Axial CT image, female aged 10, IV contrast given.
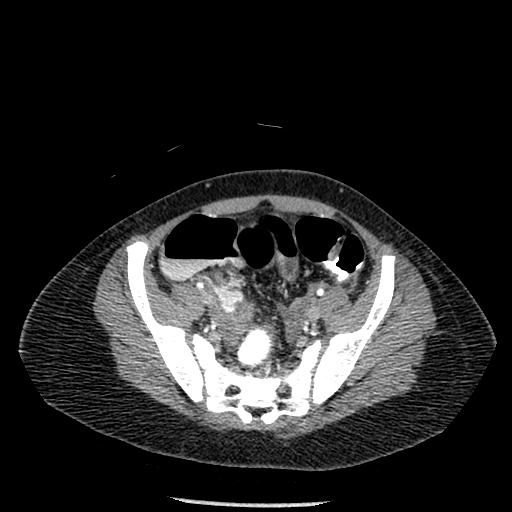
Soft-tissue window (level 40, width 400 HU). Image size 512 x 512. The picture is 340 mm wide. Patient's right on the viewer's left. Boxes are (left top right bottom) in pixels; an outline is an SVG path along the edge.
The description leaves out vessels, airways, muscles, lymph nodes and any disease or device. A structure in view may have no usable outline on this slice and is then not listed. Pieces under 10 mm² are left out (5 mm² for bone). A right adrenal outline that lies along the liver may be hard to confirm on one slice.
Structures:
| Label | Position |
|---|---|
| Large intestine | outline M194 212L234 217L243 225L255 222L261 224L275 242L273 259L259 271L218 264L205 267L178 282L166 279L159 267L162 241L175 224Z; (236 320 275 368); outline M304 214L335 218L360 236L365 247V260L356 275L349 281L339 283L320 263L308 261L300 254L296 246L293 228L297 217Z; 46.8 cm² |
| Small intestine | outline M222 268H230L239 272L246 281L243 293L251 301L254 310L250 323L244 329L240 330L232 316L224 309L210 281V275Z; outline M260 214H277L283 217L289 224L292 242L299 264L297 278L294 283L288 282L278 270V243L270 229L260 221L258 217Z; 13.2 cm² |
| Gonads (ovaries) | (216 313 235 335); (285 297 305 344); 4.5 cm² |
| Bones | outline M138 241L147 245L143 277L153 318L160 325L183 330L185 342L194 357L192 340L197 334L211 345L215 360L230 372L243 377L276 378L279 384L275 393L284 400L292 396V387L286 380L300 365L309 346L318 340L320 343L317 361L310 370L313 379L330 340L337 334L357 331L365 323L378 290L382 257L386 255L394 258L393 293L387 310L351 371L331 395L320 403H314L313 390L310 389L306 398L309 407L305 413H283L271 423H265L261 418L273 409L271 406L244 404L242 407L252 418L246 423L232 410H210L206 403L209 395L204 385L201 388L202 399L194 401L165 364L134 303L129 286L127 248Z with a hole M231 383L241 391L227 397L224 391Z |
| Skin surface | outline M261 169L315 172L357 190L426 244L462 282L481 308L493 332V349L467 399L434 436L374 461L331 471L223 467L159 455L98 433L54 408L37 388L20 354L22 326L42 289L77 253L115 223L180 188L222 174Z |